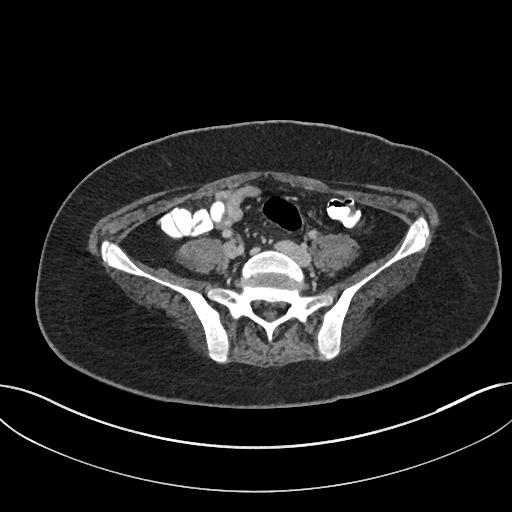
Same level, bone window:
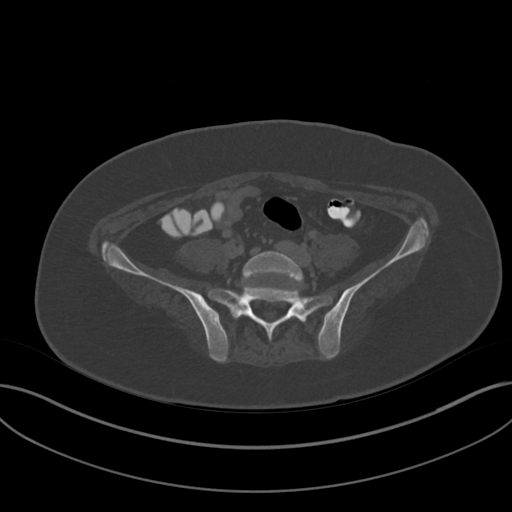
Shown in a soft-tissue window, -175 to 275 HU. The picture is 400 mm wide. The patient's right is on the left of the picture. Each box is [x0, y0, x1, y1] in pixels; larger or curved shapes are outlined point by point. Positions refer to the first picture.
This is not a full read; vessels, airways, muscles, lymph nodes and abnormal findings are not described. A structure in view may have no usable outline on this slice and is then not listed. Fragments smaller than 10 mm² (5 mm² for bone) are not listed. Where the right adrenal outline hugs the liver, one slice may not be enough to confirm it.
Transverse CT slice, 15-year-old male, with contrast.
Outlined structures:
| Label | Position |
|---|---|
| Small intestine | outline 248,185 259,188 261,193 257,197 245,196 242,199 239,207 243,216 230,226 221,229 212,228 195,236 182,236 175,239 168,235 159,223 156,224 157,220 175,207 182,207 191,214 199,209 206,209 209,213 211,203 216,200 216,192 237,189; about 15.8 cm² on this slice |
| Large intestine | [260, 194, 304, 233]; [326, 198, 360, 227]; about 12.0 cm² on this slice |
| Skeleton | outline 104,242 111,245 113,244 119,248 137,268 146,274 163,282 200,294 206,303 218,314 219,322 227,336 225,359 218,361 210,355 211,351 208,347 204,327 189,300 181,292 144,275 128,272 110,265 102,256 102,244; outline 244,286 297,290 301,298 328,296 330,302 319,306 308,314 305,321 292,316 279,323 273,329 271,339 269,339 262,325 247,315 242,314 236,318 234,317 225,304 208,295 208,292 214,288 223,291 229,290 240,295 244,290 with a hole 253,299 266,299 269,301 283,300 292,305 284,316 272,322 266,322 252,312 249,303; [243, 251, 302, 281]; outline 420,218 425,221 428,231 423,246 417,251 405,255 382,268 354,292 341,325 338,351 332,357 326,357 320,350 318,343 318,334 326,313 336,304 344,290 378,270 398,252 410,228 |
| Outer skin contour | outline 263,120 316,122 366,132 425,150 452,167 481,201 499,249 499,296 481,332 461,350 405,381 365,395 301,407 234,409 159,401 98,381 63,362 46,341 38,323 36,280 48,230 69,194 97,167 141,144 186,130 |